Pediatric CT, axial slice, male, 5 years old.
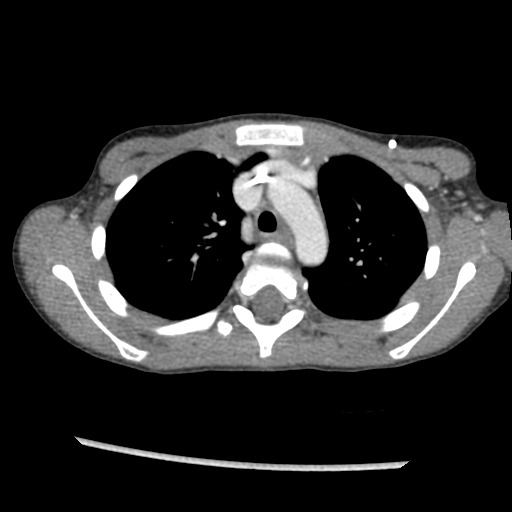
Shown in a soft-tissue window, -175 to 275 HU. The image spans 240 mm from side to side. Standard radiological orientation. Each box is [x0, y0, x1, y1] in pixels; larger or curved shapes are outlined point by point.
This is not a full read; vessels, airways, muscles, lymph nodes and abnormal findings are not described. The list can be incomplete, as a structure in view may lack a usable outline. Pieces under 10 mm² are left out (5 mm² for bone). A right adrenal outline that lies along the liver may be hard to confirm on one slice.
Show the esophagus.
Outline 281,225 287,225 290,228 295,244 293,248 287,247 276,241 263,242 259,239 259,234 274,233; about 1.1 cm² on this slice.
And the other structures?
- Right lung: outline 192,149 206,150 232,162 256,152 263,152 267,157 240,173 233,182 233,196 246,215 235,217 231,227 240,237 245,253 243,267 227,295 209,311 185,319 167,320 138,310 115,286 105,259 106,223 113,207 146,172 164,160; about 41.4 cm² on this slice
- Spinal canal: [253, 286, 284, 319]
- Left lung: outline 344,155 363,159 386,173 411,200 425,229 425,259 419,274 388,312 372,319 341,318 322,311 313,302 309,282 304,275 305,269 316,267 325,260 330,243 318,192 319,171 331,158; about 31.4 cm² on this slice
- Skeleton: outline 56,264 61,264 69,269 72,273 77,289 82,299 98,320 113,335 136,349 146,352 146,354 141,359 129,359 120,353 118,347 112,339 88,315 73,290 63,280 54,275 52,268; [91, 226, 105, 259]; outline 100,280 110,283 123,298 126,304 125,315 120,315 114,312 106,303 99,289 98,283; [115, 175, 137, 199]; outline 211,312 216,312 215,318 206,329 174,335 160,334 156,331 158,328 163,326 168,326 171,324 189,320; [218, 321, 231, 335]; outline 236,305 240,305 249,310 253,316 254,321 257,324 265,326 272,326 277,324 285,314 293,309 301,310 303,312 303,315 294,326 286,330 276,338 272,344 271,353 265,357 261,357 260,346 256,337 237,318 233,310 234,306; [236, 124, 303, 145]; [239, 264, 296, 299]; [257, 244, 289, 258]; [302, 156, 310, 165]; outline 410,302 416,302 418,304 418,308 413,317 401,327 393,330 384,331 384,319 392,312; outline 469,261 474,265 476,270 473,277 461,288 440,318 410,348 403,357 392,357 389,353 392,350 413,339 441,311 454,290 460,269 466,262; [404, 183, 428, 211]; [424, 246, 440, 278]
- Outer skin contour: outline 261,112 318,117 376,132 438,136 462,145 474,160 483,188 510,212 510,296 451,349 414,363 363,371 159,374 100,359 57,334 30,304 14,270 14,239 27,214 40,204 75,191 90,174 104,147 128,130